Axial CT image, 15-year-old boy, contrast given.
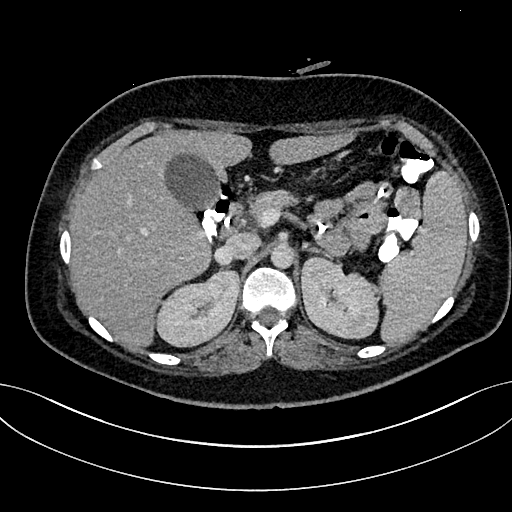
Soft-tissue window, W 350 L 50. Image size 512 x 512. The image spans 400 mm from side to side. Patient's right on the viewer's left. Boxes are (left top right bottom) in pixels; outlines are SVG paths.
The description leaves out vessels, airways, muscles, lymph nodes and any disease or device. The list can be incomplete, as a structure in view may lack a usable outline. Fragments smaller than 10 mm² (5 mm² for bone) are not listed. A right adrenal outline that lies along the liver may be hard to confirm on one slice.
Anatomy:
[{"structure": "spinal canal", "location": ["outline M264 308H272L275 310L277 314V320L274 325L265 326L260 321L259 313Z"]},
{"structure": "liver", "location": ["outline M174 130L241 136L250 141L251 149L242 160L224 168L226 182L218 169L199 153L178 152L163 163L160 172L163 190L171 200L195 216L209 246L210 262L202 273L163 294L154 314L152 342L146 346H134L115 336L84 302L73 269L72 227L84 191L108 162L148 137Z", "outline M345 133H352L355 135L353 139L345 145L304 161L290 164H279L272 160L269 155V150L272 144L281 139L328 136Z"]},
{"structure": "gallbladder", "location": ["outline M181 153L197 154L206 159L217 171L219 190L217 198L211 206L204 209H194L183 205L167 193L162 178L163 167L170 158Z"]},
{"structure": "spleen", "location": ["outline M441 170L454 181L464 205L466 243L463 263L453 288L430 321L402 343L393 345L380 336L385 313L379 289L380 274L389 262L410 246L420 230L426 183Z"]},
{"structure": "pancreas", "location": ["outline M276 190L290 192L298 200L294 204L289 206L268 208L263 209L254 214L250 213L248 206L255 196L264 192Z"]},
{"structure": "duodenum", "location": ["outline M233 201L242 205L244 211L238 225L235 228H228L223 224V222Z"]},
{"structure": "small intestine", "location": ["outline M370 180L375 183L387 181L394 189L400 186L415 188L419 192L421 218L404 217L397 206L391 203L384 209L386 225L372 236L364 253H359L352 245L341 256L330 255L313 238L307 216L314 212L313 206L318 200L340 197L360 183Z"]},
{"structure": "large intestine", "location": ["outline M225 184L231 187L232 196L228 210L219 226L217 240L215 244L211 246L202 228V217L204 211L215 204L219 196L220 188L222 185Z", "outline M389 135L407 139L417 149L428 154L432 158L434 162L433 166L429 170L421 172L417 176L416 181L413 183L407 182L400 175L394 177L391 173V167L400 158L395 154L386 157L378 152L380 142L385 136Z", "outline M392 204L396 207L403 218L416 219L418 221V224L407 241L398 232L395 234L399 250L389 261L382 262L378 256V251L383 241L388 224V219L385 213L386 208Z"]},
{"structure": "right kidney", "location": ["outline M222 271H234L239 277L235 307L226 325L216 335L194 346L177 347L165 341L156 326L157 315L164 301L179 288L204 283L212 275Z"]},
{"structure": "left kidney", "location": ["outline M310 258H322L333 262L344 275L357 273L365 278L378 307L377 323L370 334L362 338L341 337L322 329L309 318L302 296L301 274L304 264Z"]},
{"structure": "bones", "location": ["outline M64 232H67L70 239V253L67 262L63 258L60 250V240Z", "outline M91 317L100 323L107 331L111 337V340L100 335L90 325L89 319Z", "(94 160 100 167)", "outline M150 354L171 355L178 358L179 361L174 364L160 363L154 360L150 356Z", "outline M260 268L276 270L282 273L290 281L295 296L293 303L286 309L280 310L271 304H267L253 312L244 306L243 291L246 281L253 272Z", "outline M281 320H284L287 326L274 338L271 347V353L269 355L267 352L265 340L252 327V323L256 321L261 326L270 330L275 325H277Z", "outline M369 346H380L384 349L377 355L361 357L358 354L359 351Z", "outline M449 297L453 299L451 307L440 318L435 321H432L437 312Z", "outline M472 213L477 218L479 227L477 236L474 240L472 239L469 232V218Z"]},
{"structure": "skin surface", "location": ["outline M304 68L380 76L411 86L448 110L473 136L489 162L510 217V306L497 328L483 341L375 391L320 405L249 411L199 407L156 397L88 371L51 349L38 336L28 316L24 292L26 252L36 208L50 169L75 130L116 96L155 80L202 74L286 76Z"]}]